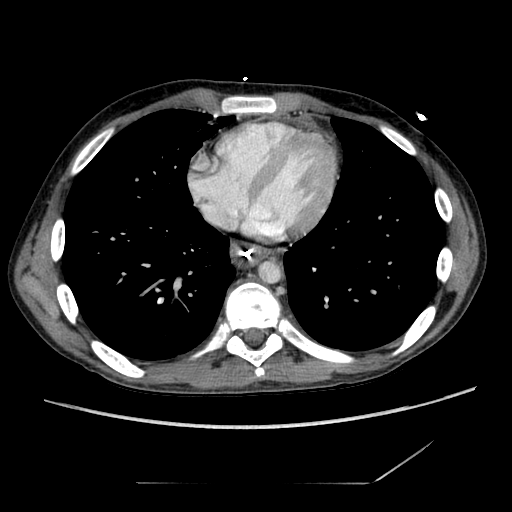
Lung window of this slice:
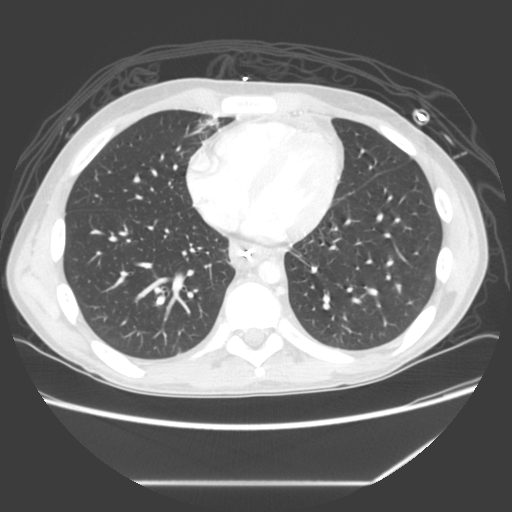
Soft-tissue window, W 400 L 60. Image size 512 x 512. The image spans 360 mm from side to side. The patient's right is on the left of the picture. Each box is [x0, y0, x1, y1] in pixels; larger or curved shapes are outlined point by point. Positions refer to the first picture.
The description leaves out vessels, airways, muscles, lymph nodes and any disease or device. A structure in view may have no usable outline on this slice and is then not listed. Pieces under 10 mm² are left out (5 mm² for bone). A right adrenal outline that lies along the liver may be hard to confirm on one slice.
Axial CT image, male aged 14, IV and oral contrast given.
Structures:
Spinal canal: [244, 328, 263, 345]
Right lung: outline 161,110 207,114 209,118 201,127 215,126 217,129 201,142 187,162 185,183 192,206 207,224 227,239 228,263 235,274 225,290 211,330 196,345 171,357 143,359 110,346 86,322 62,265 66,245 64,209 72,185 94,157 125,128 with a hole 143,261 147,261 152,266 150,268 140,266 139,264 with a hole 120,271 126,271 128,274 121,283 115,286 with a hole 178,274 184,277 184,285 178,294 189,313 177,300 167,309 173,295 171,282 with a hole 159,277 167,278 159,286 166,299 157,306 155,300 158,295 152,290 142,298 137,295; [218, 116, 232, 127]
Left lung: outline 333,118 346,118 372,128 420,166 429,183 443,229 431,296 402,333 368,349 342,349 315,339 301,325 288,300 284,255 320,223 332,203 344,167 344,148 332,124 with a hole 369,287 378,293 372,296 367,291 with a hole 325,293 330,297 330,306 326,310 323,308
Heart: outline 255,121 281,122 303,132 321,134 336,153 335,180 327,206 316,224 292,241 265,244 242,233 216,227 203,217 190,191 188,167 196,151 203,146 212,154 221,134
Esophagus: [229, 239, 265, 269]
Bones: [51, 220, 64, 260]; [57, 284, 77, 322]; outline 107,127 113,128 113,133 111,136 90,160 82,168 74,173 72,169 81,150 90,142 92,138 100,130; outline 95,341 107,346 122,355 131,364 140,369 143,372 142,375 139,377 128,376 108,365 94,351 92,343; outline 247,283 255,283 264,287 277,302 279,314 275,326 231,328 226,333 226,339 220,346 196,355 208,346 221,325 225,323 229,325 226,314 228,298 236,288; [223, 96, 276, 112]; outline 274,333 280,337 282,342 281,347 268,356 258,366 262,368 264,371 261,375 258,376 256,374 255,371 257,367 250,361 237,354 230,352 227,349 228,340 233,336 237,336 243,342 248,350 261,350 265,347 267,339 270,335; outline 281,320 286,320 299,333 315,344 339,352 349,357 351,360 348,362 332,362 318,358 308,353 282,335 282,333 278,329; outline 382,128 387,128 407,140 415,152 409,153 404,150 390,139 384,133; outline 430,307 433,307 435,312 433,319 425,331 405,349 397,353 394,353 402,345 406,333 416,319 422,312; [435, 189, 452, 221]; [436, 248, 452, 281]
Skin surface: outline 186,79 333,88 369,98 414,123 445,153 466,180 477,203 485,234 487,255 481,281 469,305 451,329 430,348 374,381 273,395 189,397 132,391 110,383 54,351 22,314 8,284 10,254 26,215 60,153 93,116 132,92